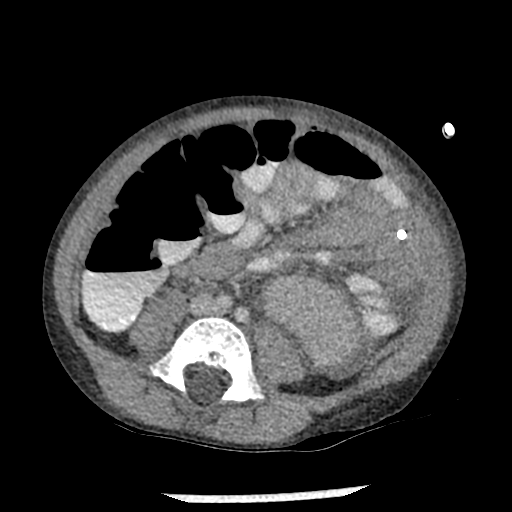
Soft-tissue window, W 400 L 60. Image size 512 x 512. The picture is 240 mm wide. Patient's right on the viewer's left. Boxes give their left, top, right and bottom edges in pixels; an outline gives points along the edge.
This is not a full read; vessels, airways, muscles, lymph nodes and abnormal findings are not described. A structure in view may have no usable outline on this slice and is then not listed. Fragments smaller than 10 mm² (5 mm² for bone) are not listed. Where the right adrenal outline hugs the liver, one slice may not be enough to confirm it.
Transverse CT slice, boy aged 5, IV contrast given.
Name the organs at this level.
Small intestine and large intestine.
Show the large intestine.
Outline (221, 122) (243, 126) (256, 144) (255, 160) (239, 175) (236, 185) (246, 205) (242, 225) (232, 234) (207, 225) (202, 242) (189, 256) (169, 268) (165, 281) (144, 300) (130, 324) (115, 332) (99, 329) (84, 311) (80, 280) (84, 259) (112, 200) (140, 163) (163, 144) (177, 136); outline (282, 275) (300, 275) (319, 280) (333, 286) (347, 298) (362, 331) (359, 351) (350, 363) (328, 370) (319, 367) (294, 335) (264, 313) (260, 299) (262, 289) (271, 279).
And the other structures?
- Small intestine: outline (260, 118) (311, 124) (367, 152) (412, 203) (431, 243) (434, 271) (425, 304) (409, 322) (384, 335) (356, 372) (341, 379) (331, 379) (326, 372) (349, 366) (362, 349) (364, 328) (345, 280) (350, 273) (364, 271) (367, 267) (363, 262) (323, 267) (298, 261) (284, 271) (240, 272) (223, 280) (177, 279) (171, 273) (175, 266) (193, 258) (202, 246) (234, 236) (246, 222) (248, 204) (238, 186) (242, 174) (254, 165) (258, 157) (258, 144) (251, 127)
- Bones: outline (204, 318) (221, 318) (242, 333) (250, 354) (253, 381) (262, 397) (242, 401) (222, 399) (232, 384) (231, 374) (219, 364) (207, 364) (202, 360) (183, 367) (184, 391) (153, 373) (151, 367) (155, 368) (171, 351) (184, 331) (194, 322)
- Skin surface: outline (236, 95) (273, 96) (318, 104) (350, 116) (387, 137) (424, 171) (441, 194) (459, 232) (466, 265) (464, 299) (455, 330) (434, 369) (405, 407) (368, 427) (318, 437) (276, 451) (232, 451) (206, 447) (152, 435) (115, 419) (87, 397) (63, 367) (48, 336) (42, 306) (43, 271) (54, 231) (72, 198) (101, 162) (134, 133) (175, 110) (204, 100)